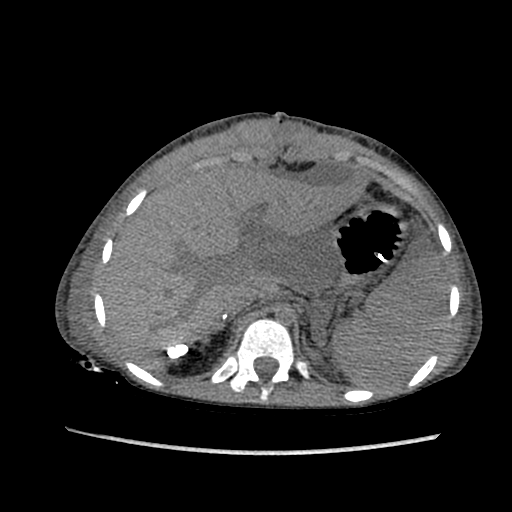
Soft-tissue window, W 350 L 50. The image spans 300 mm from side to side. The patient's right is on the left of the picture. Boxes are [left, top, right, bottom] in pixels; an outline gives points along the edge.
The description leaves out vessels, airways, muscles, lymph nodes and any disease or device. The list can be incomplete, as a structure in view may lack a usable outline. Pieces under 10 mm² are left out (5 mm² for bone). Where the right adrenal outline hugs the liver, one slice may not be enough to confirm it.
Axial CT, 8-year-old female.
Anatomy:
[{"structure": "liver", "location": ["outline 226,167 318,186 343,184 362,171 368,174 369,180 356,201 329,221 302,233 275,227 264,219 260,209 254,209 244,218 239,241 230,251 198,255 180,244 175,251 175,265 195,284 232,284 262,273 274,278 277,287 206,333 172,345 163,353 157,369 150,371 121,351 108,324 105,289 116,245 131,217 153,195 189,176"]},
{"structure": "spinal canal", "location": ["outline 259,357 273,358 278,363 276,371 270,377 262,377 258,375 255,371 254,361"]},
{"structure": "left adrenal gland", "location": ["outline 303,329 306,330 307,344 318,352 322,359 321,361 316,361 310,358 305,354 302,349 300,338 301,331"]},
{"structure": "spleen", "location": ["outline 420,218 448,282 448,313 443,337 402,384 388,389 362,387 349,380 332,358 336,328 343,319 357,315 371,292 393,271"]},
{"structure": "stomach", "location": ["outline 373,201 387,202 406,214 410,222 409,239 397,261 381,277 362,287 339,290 336,283 340,263 332,242 332,229 344,216"]},
{"structure": "bones", "location": ["[95, 295, 105, 325]", "[102, 240, 111, 262]", "[127, 192, 145, 214]", "[127, 363, 160, 385]", "outline 262,320 279,324 287,333 292,358 287,370 287,379 272,380 280,363 270,354 266,356 258,355 253,360 253,370 258,379 256,381 249,379 241,390 234,389 231,384 240,370 238,364 237,368 222,381 214,382 212,380 213,375 229,358 232,357 237,363 239,362 238,352 242,345 244,334 252,324", "[298, 363, 306, 376]", "[345, 390, 371, 401]", "outline 433,356 435,356 436,360 431,370 423,379 413,385 410,385 411,380 419,369", "[439, 226, 450, 250]", "[450, 287, 459, 314]"]},
{"structure": "skin surface", "location": ["outline 248,112 290,114 374,138 408,162 433,189 461,237 481,297 483,321 479,339 469,360 458,373 412,395 362,409 236,409 200,405 148,393 130,385 114,370 97,367 68,344 56,323 56,293 78,243 104,205 145,160 175,138 214,120"]}]